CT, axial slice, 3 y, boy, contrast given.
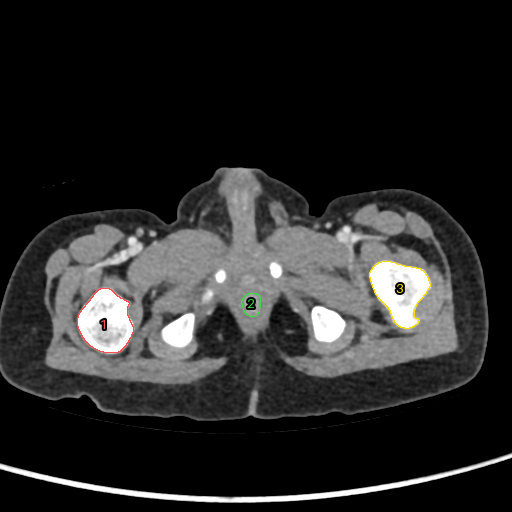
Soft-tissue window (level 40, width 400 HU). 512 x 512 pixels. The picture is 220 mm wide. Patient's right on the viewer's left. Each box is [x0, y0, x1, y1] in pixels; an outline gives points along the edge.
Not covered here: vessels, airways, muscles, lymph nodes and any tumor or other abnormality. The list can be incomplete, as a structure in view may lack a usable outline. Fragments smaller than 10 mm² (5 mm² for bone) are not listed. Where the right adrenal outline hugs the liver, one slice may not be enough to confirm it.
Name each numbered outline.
1: right proximal femur
2: rectum
3: left proximal femur
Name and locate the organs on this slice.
Rectum: [241, 293, 260, 316]
Prostate: [241, 273, 254, 285]
Right proximal femur: outline 100,288 109,288 129,302 127,314 133,326 133,332 126,345 118,352 103,352 93,348 84,340 77,326 79,312
Left proximal femur: outline 381,261 391,261 405,266 420,268 428,277 430,286 414,310 414,316 419,321 412,327 404,328 398,326 388,308 374,292 369,272 375,264
Other bones: outline 189,313 192,314 194,317 191,339 181,347 171,345 165,341 162,336 162,330 172,322; outline 316,306 320,306 335,312 343,320 345,324 342,332 332,341 321,341 317,339 315,336 311,314 312,310
Skin surface: outline 233,167 268,174 314,205 324,205 359,192 402,189 421,194 447,211 471,240 485,283 487,343 483,360 474,376 445,393 366,413 217,422 115,415 85,401 45,399 1,381 1,288 25,248 39,232 61,218 90,211 127,208 167,214 195,186 216,172